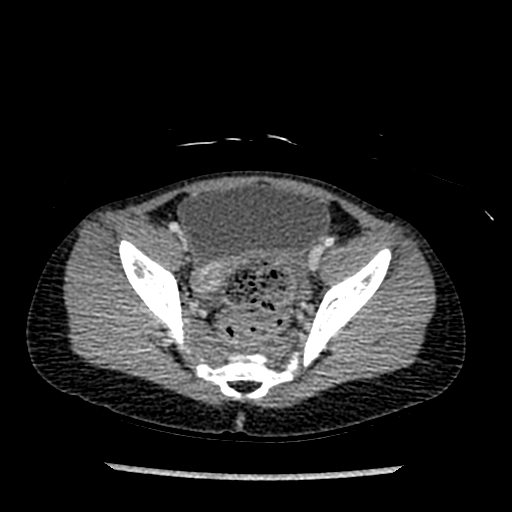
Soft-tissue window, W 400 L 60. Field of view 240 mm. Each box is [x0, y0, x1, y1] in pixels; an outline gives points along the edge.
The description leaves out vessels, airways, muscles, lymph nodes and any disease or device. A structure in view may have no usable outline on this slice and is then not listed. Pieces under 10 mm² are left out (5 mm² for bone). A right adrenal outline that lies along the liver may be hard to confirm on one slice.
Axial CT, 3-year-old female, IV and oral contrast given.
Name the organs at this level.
Urinary bladder, rectum and large intestine.
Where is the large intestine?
Outline 251,255 279,260 291,271 297,285 295,308 285,338 271,349 263,350 259,346 244,320 224,304 219,295 220,282 227,271 235,263; about 11.3 cm² on this slice.
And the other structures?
Urinary bladder: outline 253,182 266,182 316,198 327,210 327,227 301,251 289,256 240,251 203,266 194,254 182,225 179,213 181,199 187,194 233,190; about 19.9 cm² on this slice
Rectum: outline 220,313 231,314 240,322 245,334 253,342 254,347 252,350 231,351 219,343 216,339 214,332 213,322 215,317; about 2.4 cm² on this slice
Skeleton: outline 123,240 132,244 145,256 168,271 176,281 182,320 180,342 170,335 172,330 151,312 127,278 119,252; outline 256,354 263,356 265,360 262,364 268,370 277,374 286,371 291,361 296,358 297,363 296,367 291,371 291,379 271,386 267,392 259,398 251,398 248,395 262,385 261,381 254,379 227,380 227,385 241,396 236,398 226,395 221,391 219,385 197,374 196,367 200,364 205,364 212,370 215,370 231,363 252,363 253,362 248,356; outline 383,249 389,251 390,259 378,287 367,301 327,340 318,354 307,365 304,365 305,343 325,294 333,286 357,273
Outer skin contour: outline 230,170 270,170 321,180 412,225 445,268 461,305 465,349 461,367 453,381 433,398 406,409 340,429 290,437 199,433 155,425 94,405 48,383 30,358 26,324 40,275 61,241 82,219 105,204 186,178